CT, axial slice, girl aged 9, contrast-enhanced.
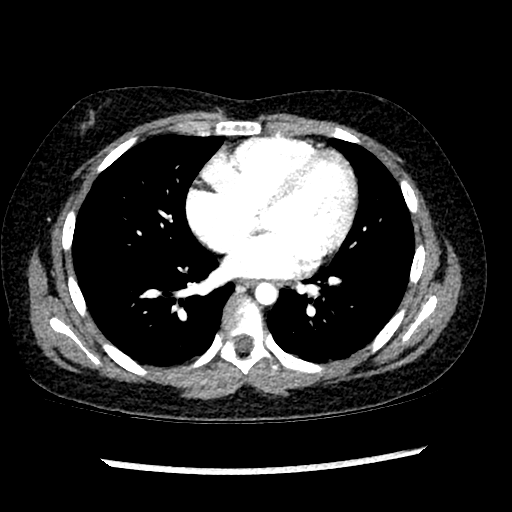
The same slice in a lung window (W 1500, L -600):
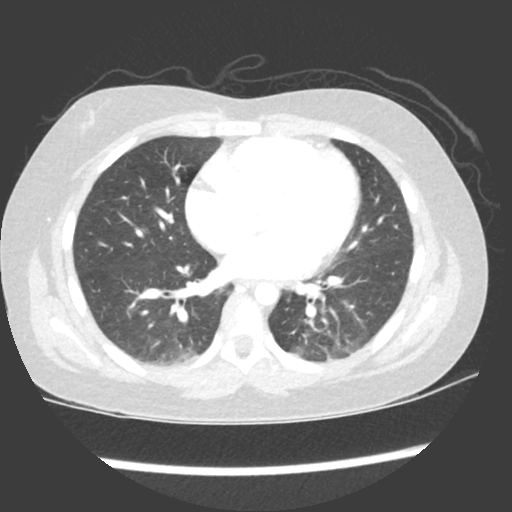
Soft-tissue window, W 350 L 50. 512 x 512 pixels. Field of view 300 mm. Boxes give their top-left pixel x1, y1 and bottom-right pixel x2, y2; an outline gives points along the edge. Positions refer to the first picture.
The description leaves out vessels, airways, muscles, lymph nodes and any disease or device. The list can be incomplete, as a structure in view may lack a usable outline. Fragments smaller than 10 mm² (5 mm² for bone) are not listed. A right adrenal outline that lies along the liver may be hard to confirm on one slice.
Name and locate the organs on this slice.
The spinal canal is at x1=234 y1=334 x2=253 y2=352. Right lung: outline [161, 136, 215, 136, 221, 140, 191, 180, 183, 204, 191, 235, 217, 264, 202, 279, 187, 281, 178, 289, 148, 287, 135, 299, 170, 298, 173, 302, 169, 314, 186, 322, 188, 312, 182, 301, 191, 296, 202, 298, 215, 290, 221, 292, 232, 285, 209, 346, 202, 353, 183, 353, 170, 362, 141, 361, 102, 332, 82, 292, 72, 252, 80, 209, 98, 177, 129, 150] with a hole [157, 207, 171, 213, 174, 222, 170, 224, 164, 220, 156, 212] with a hole [177, 265, 188, 265, 190, 274, 187, 276, 179, 272, 175, 268]. The left lung is at outline [334, 139, 360, 146, 391, 175, 409, 216, 413, 256, 403, 294, 379, 330, 346, 357, 328, 354, 324, 361, 311, 361, 297, 352, 285, 351, 276, 342, 268, 326, 268, 317, 282, 292, 290, 290, 305, 297, 307, 319, 304, 321, 313, 327, 316, 300, 323, 304, 326, 301, 323, 291, 343, 287, 342, 277, 326, 276, 325, 270, 336, 259, 354, 225, 360, 205, 360, 179, 350, 160, 331, 143]. The heart is at outline [251, 137, 317, 140, 338, 152, 354, 173, 357, 195, 350, 227, 334, 254, 306, 277, 265, 279, 239, 274, 227, 267, 195, 236, 188, 222, 186, 199, 198, 173, 218, 151]. Esophagus at x1=237 y1=279 x2=257 y2=288. Right breast: outline [107, 98, 109, 98, 110, 103, 97, 111, 95, 114, 94, 125, 87, 130, 82, 138, 79, 135, 80, 124, 87, 117, 88, 111, 95, 108]. Skeleton: outline [52, 318, 57, 318, 65, 324, 72, 331, 80, 343, 92, 355, 97, 358, 99, 362, 93, 362, 80, 346, 68, 335, 53, 329, 49, 322]; x1=62 y1=212 x2=74 y2=248; outline [70, 278, 72, 278, 76, 283, 83, 297, 85, 309, 82, 315, 73, 304, 69, 293, 68, 281]; outline [132, 138, 134, 138, 134, 141, 129, 147, 106, 167, 101, 170, 98, 170, 103, 160, 112, 150, 120, 144]; outline [106, 344, 114, 347, 126, 355, 142, 368, 145, 371, 145, 373, 137, 374, 122, 367, 111, 358, 105, 350, 104, 346]; outline [246, 300, 253, 303, 258, 310, 263, 335, 262, 344, 269, 356, 261, 357, 251, 366, 247, 373, 244, 373, 236, 365, 222, 357, 222, 348, 220, 347, 207, 362, 195, 367, 194, 364, 210, 348, 216, 335, 220, 337, 222, 347, 227, 342, 232, 344, 235, 357, 237, 359, 246, 360, 251, 357, 250, 354, 254, 347, 254, 338, 243, 332, 235, 335, 231, 334, 231, 332, 238, 326, 238, 323, 243, 316, 241, 313, 238, 313, 238, 310]; x1=216 y1=122 x2=259 y2=134; outline [268, 335, 270, 335, 273, 341, 287, 354, 314, 364, 321, 369, 315, 372, 304, 372, 286, 367, 266, 345, 265, 340]; x1=333 y1=128 x2=358 y2=141; outline [401, 311, 403, 311, 403, 317, 399, 325, 388, 340, 379, 348, 374, 350, 373, 344, 376, 337, 384, 327]; outline [403, 181, 409, 185, 416, 197, 417, 208, 415, 211, 412, 211, 406, 203, 401, 188, 401, 184]; outline [432, 296, 435, 296, 437, 300, 433, 311, 417, 325, 406, 340, 403, 340, 403, 336, 416, 320, 423, 306]; x1=410 y1=246 x2=424 y2=282. The outer skin contour is at outline [131, 86, 187, 88, 238, 99, 307, 90, 353, 90, 389, 100, 415, 117, 440, 146, 463, 184, 475, 210, 485, 248, 487, 278, 483, 307, 473, 334, 458, 358, 427, 387, 375, 409, 277, 423, 183, 423, 143, 419, 69, 401, 40, 386, 22, 358, 1, 292, 1, 218, 26, 166, 58, 121, 77, 102, 91, 94].